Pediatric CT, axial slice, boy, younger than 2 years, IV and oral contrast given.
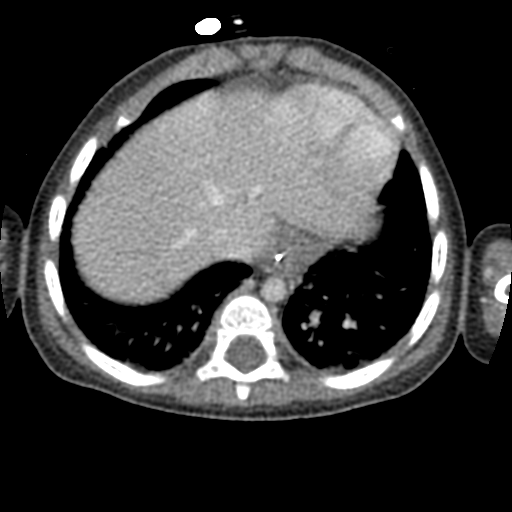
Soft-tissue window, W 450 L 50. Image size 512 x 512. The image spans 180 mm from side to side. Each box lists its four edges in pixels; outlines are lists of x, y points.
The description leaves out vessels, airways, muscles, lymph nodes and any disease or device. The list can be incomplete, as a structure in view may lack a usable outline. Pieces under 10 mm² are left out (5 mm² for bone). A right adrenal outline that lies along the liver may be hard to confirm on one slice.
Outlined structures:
The right lung is at outline (68, 223) (71, 259) (78, 280) (95, 296) (114, 306) (137, 309) (161, 304) (201, 272) (225, 262) (243, 265) (247, 273) (220, 299) (194, 347) (178, 355) (166, 367) (150, 368) (131, 357) (116, 357) (100, 348) (72, 314) (60, 275) (61, 239); outline (100, 151) (107, 151) (110, 153) (110, 155) (89, 180) (88, 185) (82, 191) (82, 194) (77, 202) (77, 194) (82, 179) (94, 157); left=113, top=133, right=126, bottom=146; outline (200, 80) (206, 80) (211, 83) (209, 86) (194, 92) (174, 104) (164, 108) (155, 115) (143, 121) (140, 121) (150, 103) (160, 93) (180, 83); area 13.5 cm². Liver at outline (233, 81) (264, 86) (267, 98) (285, 114) (312, 166) (336, 189) (375, 213) (379, 217) (378, 226) (362, 239) (334, 240) (278, 217) (272, 236) (252, 261) (238, 257) (216, 259) (168, 292) (146, 301) (114, 299) (100, 293) (83, 276) (73, 248) (74, 223) (88, 190) (119, 151) (145, 126) (201, 93); area 47.0 cm². Vertebral canal: outline (240, 335) (248, 335) (256, 338) (265, 350) (262, 362) (250, 371) (245, 372) (239, 370) (229, 361) (226, 355) (228, 344) (234, 338). Esophagus at outline (277, 239) (283, 239) (291, 242) (296, 246) (298, 250) (298, 259) (295, 268) (291, 273) (287, 275) (280, 275) (270, 272) (261, 267) (258, 263) (258, 257) (262, 249) (267, 244); area 1.4 cm². Heart: outline (297, 83) (322, 84) (342, 90) (364, 103) (395, 131) (398, 138) (396, 160) (371, 207) (343, 192) (320, 172) (304, 149) (287, 114) (270, 99); area 11.3 cm². Left lung: outline (402, 150) (409, 154) (419, 175) (431, 235) (430, 272) (423, 302) (407, 332) (379, 356) (351, 368) (318, 368) (304, 359) (289, 342) (282, 327) (282, 309) (309, 267) (318, 259) (338, 247) (354, 250) (377, 233) (382, 221) (380, 197); area 22.0 cm². The bone is at left=44, top=261, right=63, bottom=314; left=49, top=196, right=65, bottom=239; left=70, top=138, right=96, bottom=182; outline (85, 345) (95, 349) (112, 360) (125, 365) (140, 374) (158, 376) (163, 380) (148, 385) (134, 385) (122, 381) (98, 366) (86, 353) (84, 349); outline (240, 296) (253, 297) (266, 308) (271, 319) (271, 325) (266, 330) (273, 334) (274, 359) (287, 377) (286, 379) (263, 377) (255, 381) (244, 382) (227, 376) (215, 376) (203, 380) (198, 376) (198, 370) (212, 358) (217, 344) (217, 331) (222, 327) (220, 319) (226, 306) with a hole (238, 334) (254, 335) (268, 354) (264, 364) (247, 374) (241, 373) (223, 359) (230, 341); outline (387, 359) (391, 359) (392, 361) (390, 364) (378, 376) (362, 385) (343, 389) (331, 387) (324, 382) (326, 378) (343, 376) (376, 362); left=410, top=292, right=439, bottom=344; left=420, top=166, right=438, bottom=218; left=432, top=232, right=446, bottom=280; left=494, top=274, right=509, bottom=303. Body surface (skin) at outline (258, 33) (325, 40) (359, 55) (384, 72) (411, 100) (436, 145) (464, 213) (467, 241) (470, 243) (489, 226) (510, 227) (511, 283) (507, 304) (510, 312) (486, 356) (482, 358) (470, 353) (460, 337) (446, 361) (407, 393) (334, 414) (272, 421) (226, 420) (169, 413) (64, 379) (45, 363) (34, 347) (25, 328) (21, 301) (18, 299) (12, 309) (1, 301) (1, 214) (14, 211) (23, 225) (28, 225) (39, 188) (59, 152) (96, 102) (125, 75) (177, 46) (197, 46) (221, 38).